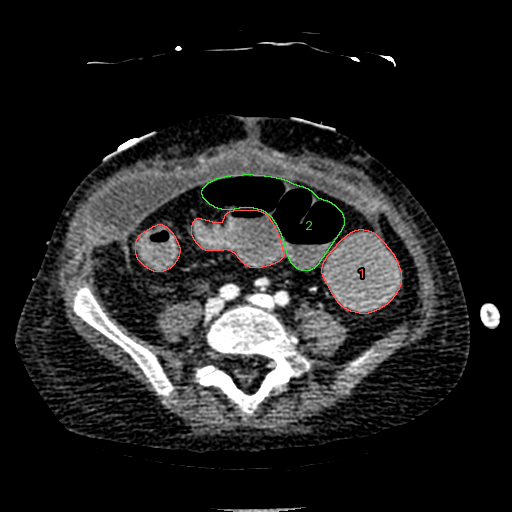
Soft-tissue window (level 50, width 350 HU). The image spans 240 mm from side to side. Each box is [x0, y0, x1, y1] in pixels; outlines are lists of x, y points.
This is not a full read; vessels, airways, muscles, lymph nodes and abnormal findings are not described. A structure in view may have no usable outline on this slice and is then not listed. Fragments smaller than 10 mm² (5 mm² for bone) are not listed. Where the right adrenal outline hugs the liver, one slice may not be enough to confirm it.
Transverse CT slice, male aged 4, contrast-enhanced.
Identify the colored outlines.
1: large bowel
2: small bowel
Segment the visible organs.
The small bowel is at outline 242,174 271,176 303,186 342,212 344,225 314,268 301,270 290,262 276,224 264,211 252,207 221,209 202,197 201,190 208,182. The large bowel is at [135, 224, 180, 271]; outline 233,210 258,210 265,213 275,226 284,256 270,265 249,267 230,250 202,249 191,235 191,225 194,219 221,222 224,215; outline 358,229 375,233 394,254 401,271 401,284 393,298 384,306 368,313 350,311 341,306 321,273 322,263 330,251 347,234. The bone is at outline 83,288 89,291 106,318 122,334 153,355 171,386 171,389 166,394 158,391 140,364 130,353 120,344 88,323 75,311 74,303 76,297 78,292; outline 246,306 272,316 282,328 293,351 308,364 307,371 301,375 293,374 286,382 273,386 249,412 244,411 218,385 204,385 197,376 199,370 212,366 227,375 245,395 252,396 276,367 277,362 262,353 220,351 209,342 208,333 218,320 225,314; [352, 357, 364, 365]. Body surface (skin): outline 221,113 300,118 333,128 385,165 429,215 457,268 469,305 472,330 467,361 460,378 432,408 407,423 356,439 249,453 196,453 86,437 65,425 47,403 24,363 16,333 28,292 66,202 79,183 116,149 123,150 138,138 167,126.